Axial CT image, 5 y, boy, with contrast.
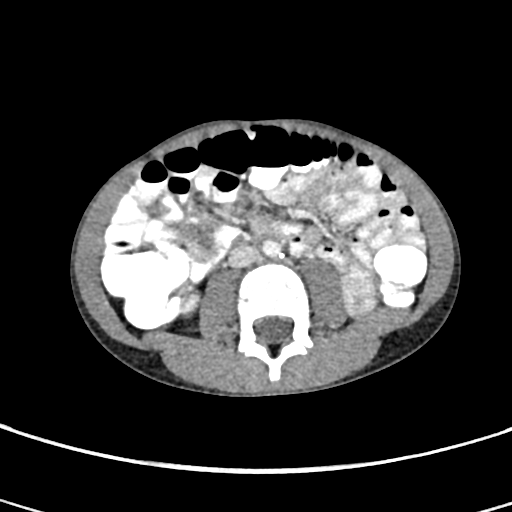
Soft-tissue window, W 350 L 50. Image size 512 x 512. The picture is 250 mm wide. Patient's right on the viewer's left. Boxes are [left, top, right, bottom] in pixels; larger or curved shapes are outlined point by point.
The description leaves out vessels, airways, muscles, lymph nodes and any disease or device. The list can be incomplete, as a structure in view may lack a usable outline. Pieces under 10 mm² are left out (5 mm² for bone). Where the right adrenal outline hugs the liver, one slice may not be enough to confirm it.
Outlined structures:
[{"structure": "large intestine", "location": ["outline 256,123 325,134 349,143 355,148 355,153 345,162 333,162 307,173 290,171 267,189 253,187 240,175 229,171 208,166 198,169 191,180 183,227 189,242 185,299 168,325 152,329 134,326 124,316 121,301 106,291 100,274 104,233 118,201 146,161 212,134", "outline 396,244 415,246 426,257 424,276 415,288 413,302 406,307 395,307 382,301 379,285 380,277 373,266 374,254 378,250 385,246"], "area": "about 52.2 cm² on this slice"},
{"structure": "right kidney", "location": ["[182, 293, 199, 313]"]},
{"structure": "small intestine", "location": ["outline 356,147 377,159 403,189 417,210 420,229 426,238 425,251 412,243 400,242 383,245 373,252 371,266 378,276 380,301 371,311 359,319 351,318 345,310 342,280 335,266 312,253 293,257 283,238 232,246 202,280 196,284 190,281 191,245 185,225 188,208 193,203 201,204 211,215 233,225 241,226 255,213 265,212 305,220 334,242 346,242 356,228 355,223 342,228 327,215 314,213 305,207 272,203 263,192 290,173 308,174 334,163 344,164 356,155", "[193, 168, 242, 204]"], "area": "about 42.9 cm² on this slice"},
{"structure": "skeleton", "location": ["outline 271,264 285,266 301,281 308,306 307,335 312,342 311,347 305,349 306,353 285,359 280,366 277,380 270,379 269,366 263,360 247,356 238,349 241,317 237,297 240,285 249,272 with a hole 276,314 289,316 294,320 294,341 285,346 277,358 271,359 265,348 254,341 252,322 264,315"]},
{"structure": "outer skin contour", "location": ["outline 218,120 303,120 330,126 384,148 427,183 451,221 461,266 451,310 426,343 384,369 327,389 291,395 224,397 187,391 151,379 117,359 92,334 80,314 70,281 70,254 84,211 115,172 177,134"]}]